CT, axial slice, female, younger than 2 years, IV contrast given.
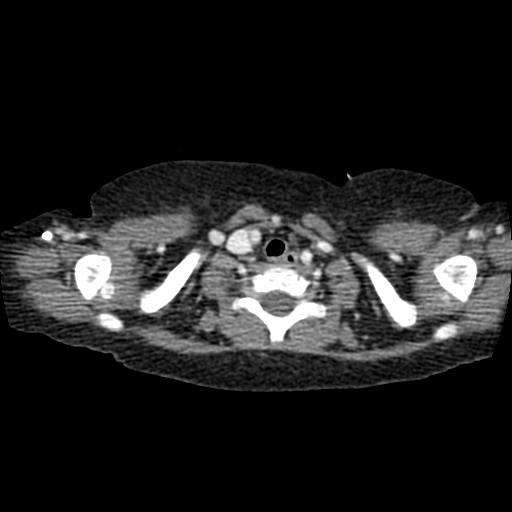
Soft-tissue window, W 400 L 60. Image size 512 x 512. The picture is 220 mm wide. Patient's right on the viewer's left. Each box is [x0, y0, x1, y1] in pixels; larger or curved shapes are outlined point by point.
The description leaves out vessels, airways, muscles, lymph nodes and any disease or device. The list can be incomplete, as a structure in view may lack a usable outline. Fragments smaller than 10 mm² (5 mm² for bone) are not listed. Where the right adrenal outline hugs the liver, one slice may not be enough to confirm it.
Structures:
Spinal canal: outline 269,291 280,291 293,296 296,300 292,310 286,315 277,315 267,311 262,306 261,299 264,294
Esophagus: [272, 252, 297, 264]
Skeleton: outline 92,254 108,257 111,268 109,272 109,277 103,286 97,290 95,295 89,299 86,299 77,286 75,278 75,268 76,264 81,258; [100, 314, 120, 328]; outline 192,252 197,252 195,255 198,258 198,262 175,295 166,304 155,311 147,312 143,310 141,307 142,298 146,294 158,288 165,281 169,273; outline 246,297 255,299 264,311 277,317 284,317 289,315 296,306 304,301 323,306 325,308 325,313 322,316 309,315 299,319 284,332 281,340 272,341 270,337 270,330 258,316 245,307 233,307 233,304 236,300; outline 368,264 375,268 387,280 400,299 414,306 416,312 415,320 413,323 409,325 401,325 392,317 376,291 367,270; outline 458,255 471,258 476,266 475,280 465,301 462,301 445,289 440,284 434,273 436,266; [436, 326, 454, 337]
Outer skin contour: outline 180,159 258,162 334,179 379,168 401,168 449,181 501,205 510,212 511,282 507,300 510,304 492,348 474,362 412,381 357,389 262,393 214,389 143,373 101,353 17,327 1,303 4,299 0,272 1,231 45,212 80,210 114,178 137,168